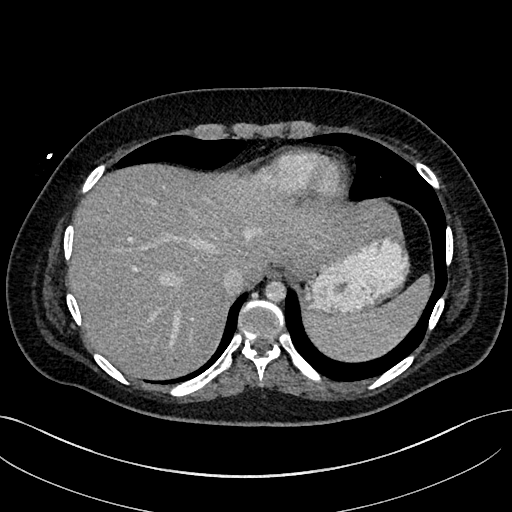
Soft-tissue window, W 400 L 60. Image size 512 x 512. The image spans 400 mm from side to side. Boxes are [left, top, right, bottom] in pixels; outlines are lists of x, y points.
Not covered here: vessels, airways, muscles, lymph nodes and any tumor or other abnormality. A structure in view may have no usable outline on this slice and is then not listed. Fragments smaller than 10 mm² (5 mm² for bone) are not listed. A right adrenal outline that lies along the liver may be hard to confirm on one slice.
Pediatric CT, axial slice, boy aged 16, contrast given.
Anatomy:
Spinal canal at [253, 337, 268, 351]. The right lung is at outline 167,136 186,136 197,140 240,140 244,142 244,145 228,161 208,169 164,159 124,166 119,165 119,162 131,152; outline 242,295 245,296 245,298 237,312 235,329 233,331 231,338 227,346 221,352 221,354 213,362 207,365 209,360 216,353 222,341 222,337 224,335 224,331 226,328 226,323 228,321 228,313 233,304. Left lung: outline 324,134 350,134 365,138 402,158 432,188 445,218 447,280 443,292 433,304 423,337 414,349 388,369 349,381 321,373 302,356 286,325 286,297 290,292 295,294 303,331 318,352 343,364 370,362 391,352 422,317 436,283 434,249 428,223 410,203 391,195 363,199 351,196 358,169 357,158 339,145 311,141 315,136. Heart at outline 286,146 320,147 340,153 347,162 350,173 347,192 334,200 305,201 253,186 250,178 255,171 271,154. Esophagus at [265, 268, 282, 279]. Liver: outline 146,164 201,174 232,174 261,192 305,203 383,200 393,208 401,235 392,232 373,235 328,257 306,277 296,281 290,279 280,265 271,263 252,287 235,296 227,309 219,341 203,363 176,377 134,377 103,355 86,328 74,282 73,241 84,204 96,184 108,174. Spleen at outline 424,274 429,278 429,290 417,319 407,333 381,355 359,361 336,359 319,349 310,337 305,325 308,314 348,317 371,312 393,300. Stomach: outline 383,234 397,236 409,260 407,275 397,293 366,311 350,315 326,315 304,307 300,291 319,265. The bones are at [64, 226, 73, 259]; outline 69,294 73,296 78,306 81,318 79,324 74,319 68,307 66,297; outline 100,166 103,166 103,171 101,175 89,189 84,191 83,187 86,180 90,174; outline 96,354 100,355 108,361 121,374 127,383 121,382 104,370 95,360 94,356; outline 237,335 239,335 241,339 236,348 231,352 231,360 226,368 200,388 192,392 179,396 171,393 171,391 179,385 195,378 211,367 230,345 234,337; outline 245,330 255,335 253,339 250,339 248,341 250,348 256,352 254,355 255,358 266,358 269,355 268,352 273,348 274,345 276,345 279,348 279,354 277,357 271,359 265,365 261,379 259,377 258,369 254,362 248,357 246,357 242,352 245,342 248,338 244,332; outline 256,300 269,302 276,306 281,312 283,322 282,324 280,324 278,317 269,308 257,305 244,310 250,302; outline 283,334 289,337 290,342 295,351 317,373 319,376 318,380 314,380 305,375 294,363 292,356 280,340 280,337; outline 410,356 412,357 411,363 402,372 380,385 373,388 370,387 383,374; outline 417,164 422,164 431,171 437,181 436,187 421,175 417,169; outline 440,299 443,300 443,308 435,325 432,328 430,328 430,317 436,303; [446, 228, 452, 263]. The skin surface is at outline 281,86 333,88 384,100 420,120 457,155 497,225 510,267 509,297 499,332 489,352 474,367 380,411 332,423 294,427 211,425 162,419 127,409 41,373 26,358 14,336 6,304 6,273 16,237 62,159 101,122 150,98 204,88.